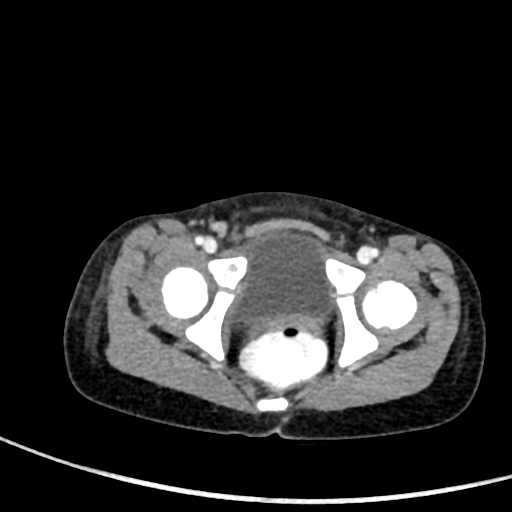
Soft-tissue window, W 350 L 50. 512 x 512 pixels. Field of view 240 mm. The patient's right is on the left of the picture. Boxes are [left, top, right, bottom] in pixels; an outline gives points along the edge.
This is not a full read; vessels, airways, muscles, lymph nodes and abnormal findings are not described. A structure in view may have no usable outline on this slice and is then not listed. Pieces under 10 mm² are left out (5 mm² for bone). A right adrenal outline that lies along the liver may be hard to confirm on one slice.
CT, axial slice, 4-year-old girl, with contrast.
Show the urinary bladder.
Outline 284,233 310,236 322,245 324,273 332,294 331,309 321,319 290,316 248,329 234,328 230,315 248,272 246,243 260,236.
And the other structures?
Rectum: outline 288,322 299,324 322,339 327,347 328,359 323,369 309,380 290,389 276,391 248,377 241,369 238,357 249,342 271,328
Uterus and cervix: [291, 318, 320, 331]
Right femoral head: [163, 268, 207, 317]
Left femoral head: [363, 281, 416, 327]
Other bones: outline 219,291 233,295 233,299 225,311 221,324 220,340 223,358 220,360 216,359 191,341 186,335 186,330 199,321 209,311 214,302 215,296; [208, 257, 246, 289]; [257, 398, 287, 410]; [326, 259, 365, 294]; outline 346,296 351,296 353,298 357,318 361,324 375,337 377,340 377,347 373,351 352,363 341,366 340,359 345,332 342,313 337,299 339,297
Skin surface: outline 256,191 296,192 334,200 434,237 461,256 471,270 481,296 486,344 477,389 457,416 441,425 408,433 341,443 300,444 276,438 212,435 161,425 98,405 77,390 64,360 64,323 80,274 102,240 116,227 137,216 178,210